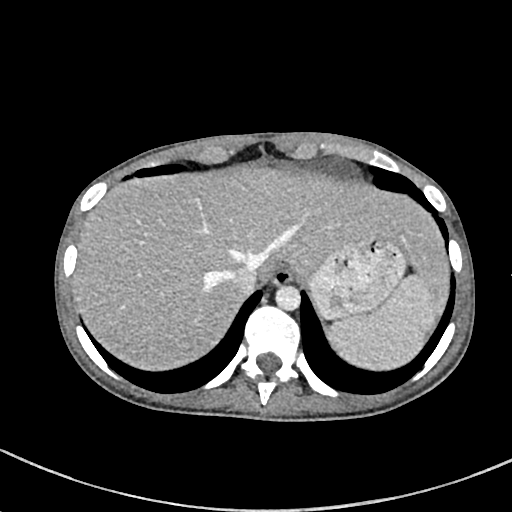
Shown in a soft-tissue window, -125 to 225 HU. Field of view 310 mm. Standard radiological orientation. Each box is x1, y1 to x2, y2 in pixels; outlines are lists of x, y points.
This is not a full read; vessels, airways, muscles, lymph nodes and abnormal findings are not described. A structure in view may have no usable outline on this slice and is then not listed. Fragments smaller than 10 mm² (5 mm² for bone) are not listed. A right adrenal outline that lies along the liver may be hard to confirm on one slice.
Axial CT, female aged 15, contrast given.
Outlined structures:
- Spinal canal: outline [263, 354, 272, 354, 278, 358, 280, 365, 275, 371, 266, 373, 259, 366, 257, 360, 258, 357]
- Right lung: outline [254, 293, 259, 293, 260, 297, 243, 324, 243, 334, 235, 354, 216, 375, 192, 389, 163, 393, 137, 385, 113, 369, 98, 349, 101, 347, 122, 364, 142, 372, 178, 370, 207, 356, 226, 337, 240, 309]; x1=139 y1=167 x2=179 y2=175
- Left lung: outline [304, 295, 319, 321, 325, 341, 332, 352, 349, 366, 367, 372, 392, 372, 409, 364, 424, 349, 436, 331, 450, 299, 452, 307, 439, 340, 410, 377, 386, 391, 354, 393, 338, 389, 323, 381, 310, 366, 302, 343, 300, 306]; outline [375, 168, 380, 168, 388, 172, 393, 172, 406, 178, 425, 197, 425, 199, 432, 206, 433, 210, 428, 210, 419, 201, 408, 193, 402, 191, 392, 191, 390, 189, 384, 189, 379, 187, 374, 182]; x1=437 y1=219 x2=446 y2=235
- Heart: outline [329, 156, 341, 157, 351, 161, 361, 171, 363, 177, 361, 179, 352, 179, 309, 174, 284, 169, 259, 161, 263, 158, 272, 158, 291, 162, 303, 162, 318, 160]
- Esophagus: outline [280, 267, 287, 269, 290, 273, 290, 281, 283, 286, 277, 286, 271, 281, 271, 275, 273, 270]
- Liver: outline [247, 165, 362, 182, 375, 190, 406, 196, 416, 202, 434, 221, 445, 249, 447, 283, 442, 310, 436, 308, 427, 281, 396, 243, 383, 235, 362, 233, 332, 249, 302, 284, 297, 282, 290, 267, 284, 263, 274, 265, 268, 280, 242, 300, 220, 340, 210, 350, 189, 361, 164, 369, 148, 369, 133, 365, 111, 352, 94, 336, 82, 318, 74, 290, 80, 234, 91, 210, 108, 192, 130, 180]
- Spleen: outline [410, 274, 425, 281, 435, 307, 433, 330, 415, 355, 399, 366, 383, 370, 360, 367, 339, 355, 328, 340, 329, 327, 334, 322, 374, 311]
- Stomach: outline [368, 234, 385, 238, 399, 248, 406, 261, 403, 277, 375, 308, 334, 321, 321, 319, 308, 292, 312, 274, 322, 260, 340, 245]
- Bones: outline [71, 245, 76, 249, 77, 252, 76, 262, 73, 271, 69, 275, 66, 275, 63, 263, 64, 254, 67, 248]; outline [78, 326, 83, 329, 91, 343, 105, 362, 107, 368, 115, 377, 104, 371, 85, 351, 76, 332, 76, 328]; outline [99, 183, 105, 184, 105, 193, 89, 209, 81, 209, 81, 201, 85, 193, 95, 184]; outline [266, 306, 280, 310, 297, 326, 299, 337, 295, 358, 290, 366, 297, 376, 290, 376, 282, 381, 276, 374, 282, 366, 281, 358, 273, 351, 265, 351, 255, 357, 255, 363, 261, 373, 252, 377, 242, 367, 242, 364, 248, 359, 246, 353, 225, 381, 207, 388, 206, 385, 230, 363, 241, 345, 248, 351, 249, 344, 245, 335, 246, 324, 256, 310]; x1=258 y1=382 x2=275 y2=404; outline [300, 354, 303, 355, 311, 371, 323, 383, 331, 388, 336, 393, 336, 395, 331, 396, 322, 394, 310, 385, 296, 363]; outline [375, 151, 389, 158, 395, 163, 398, 169, 396, 171, 370, 163, 370, 161, 375, 157]; outline [452, 323, 454, 326, 454, 332, 444, 352, 424, 374, 417, 379, 414, 379, 423, 370, 428, 358, 436, 348, 444, 332]; outline [426, 186, 433, 186, 442, 195, 445, 202, 445, 208, 442, 211, 437, 209, 426, 197, 424, 193, 424, 188]; outline [451, 240, 453, 240, 460, 249, 461, 267, 458, 271, 453, 267, 449, 258, 448, 248]
- Skin surface: outline [259, 132, 325, 132, 372, 142, 423, 173, 449, 198, 471, 255, 475, 288, 473, 327, 458, 364, 423, 395, 384, 413, 332, 421, 263, 421, 173, 413, 143, 407, 114, 395, 93, 380, 70, 353, 56, 314, 54, 266, 68, 214, 81, 192, 103, 173, 154, 148, 209, 136]